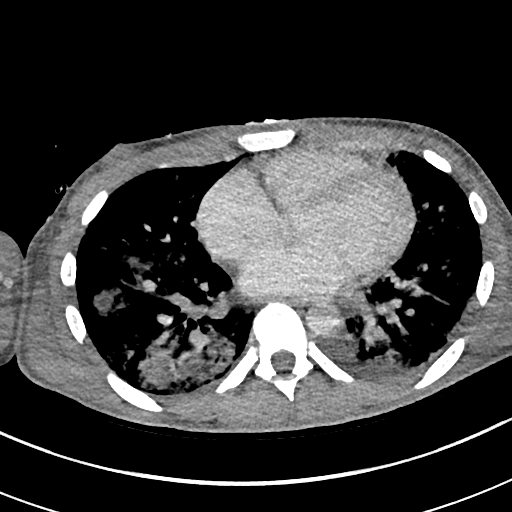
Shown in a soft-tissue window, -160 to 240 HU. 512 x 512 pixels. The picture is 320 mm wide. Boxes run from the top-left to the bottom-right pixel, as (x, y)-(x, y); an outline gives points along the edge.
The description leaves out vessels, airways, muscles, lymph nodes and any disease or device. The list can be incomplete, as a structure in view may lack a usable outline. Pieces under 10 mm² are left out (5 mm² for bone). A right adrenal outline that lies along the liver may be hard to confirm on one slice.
Axial CT image, boy, 16 years old, with contrast.
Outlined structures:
The right lung is at outline (220, 162) (232, 165) (203, 194) (189, 224) (210, 261) (229, 277) (231, 285) (216, 295) (207, 294) (208, 303) (196, 303) (178, 291) (163, 295) (185, 316) (180, 323) (185, 332) (185, 345) (181, 341) (184, 333) (180, 335) (174, 331) (174, 316) (157, 313) (155, 319) (163, 330) (144, 349) (135, 368) (136, 382) (132, 384) (111, 367) (86, 329) (76, 290) (76, 256) (80, 242) (108, 198) (130, 180) (152, 170) (202, 167) with a hole (166, 233) (171, 238) (168, 243) (161, 241) with a hole (125, 255) (137, 255) (144, 261) (153, 262) (151, 270) (144, 276) (158, 285) (154, 293) (135, 288) (135, 279) (123, 261) with a hole (200, 281) (208, 282) (206, 293) (197, 286) with a hole (112, 286) (122, 290) (126, 306) (101, 316) (91, 302) (93, 296); (188, 319)-(193, 326); outline (232, 309) (242, 310) (246, 314) (250, 314) (252, 316) (251, 325) (247, 335) (247, 340) (240, 353) (237, 353) (236, 351) (236, 344) (228, 336) (218, 331) (211, 323) (213, 320) (223, 319). Heart: outline (296, 150) (339, 152) (372, 160) (390, 169) (409, 195) (414, 222) (407, 243) (381, 274) (356, 289) (315, 296) (263, 293) (233, 278) (212, 258) (201, 239) (197, 226) (200, 205) (223, 176) (258, 156). Esophagus at outline (268, 295) (300, 296) (306, 298) (308, 300) (308, 303) (306, 305) (300, 306) (283, 301) (271, 301) (265, 298) (265, 296). Spinal canal at outline (279, 351) (286, 351) (291, 354) (293, 358) (293, 366) (289, 371) (280, 372) (273, 366) (273, 357). The left lung is at (346, 317)-(363, 334); (358, 345)-(375, 359); outline (400, 151) (421, 157) (453, 178) (467, 198) (479, 228) (482, 248) (475, 290) (459, 319) (447, 333) (445, 342) (416, 365) (399, 358) (378, 323) (382, 316) (388, 323) (396, 322) (395, 310) (402, 301) (398, 297) (381, 302) (371, 302) (367, 298) (372, 286) (386, 279) (398, 290) (409, 291) (414, 296) (422, 293) (417, 284) (400, 277) (393, 267) (404, 253) (417, 221) (411, 193) (397, 169) (388, 161) (391, 154). Bones at outline (68, 253) (71, 254) (75, 259) (75, 279) (72, 284) (66, 285) (62, 281) (60, 270) (62, 262) (66, 254); outline (68, 306) (72, 306) (78, 311) (84, 325) (85, 335) (80, 342) (76, 339) (68, 325) (65, 315) (66, 308); outline (102, 191) (104, 191) (107, 194) (105, 201) (96, 214) (86, 224) (83, 224) (82, 215) (84, 211) (96, 195); outline (111, 373) (133, 388) (144, 393) (152, 399) (161, 409) (159, 411) (147, 410) (138, 407) (124, 399) (110, 385) (107, 377); outline (276, 302) (285, 304) (296, 313) (306, 340) (312, 342) (329, 360) (350, 376) (351, 381) (332, 377) (307, 353) (306, 359) (312, 367) (296, 381) (293, 399) (290, 400) (274, 382) (278, 379) (290, 380) (296, 376) (292, 372) (296, 357) (291, 351) (280, 349) (270, 356) (275, 374) (268, 380) (255, 372) (260, 362) (258, 357) (236, 386) (220, 393) (216, 390) (251, 347) (256, 349) (255, 353) (259, 356) (260, 343) (254, 333) (254, 320) (268, 304); outline (284, 130) (291, 130) (293, 132) (293, 135) (286, 144) (280, 147) (259, 149) (256, 151) (246, 148) (238, 140) (239, 138) (247, 134) (276, 132); outline (459, 339) (463, 339) (464, 341) (463, 349) (452, 366) (444, 374) (426, 386) (421, 388) (415, 387) (424, 377) (426, 372) (434, 362) (455, 341); outline (425, 150) (434, 152) (443, 158) (449, 164) (450, 170) (444, 171) (429, 162) (424, 157); outline (472, 192) (476, 193) (480, 197) (486, 208) (486, 218) (481, 223) (475, 218) (470, 206) (469, 197); outline (486, 262) (490, 262) (493, 266) (494, 279) (488, 298) (482, 305) (476, 294) (476, 288) (480, 272) (483, 265). The skin surface is at outline (316, 116) (362, 116) (421, 124) (454, 140) (479, 165) (511, 213) (509, 359) (420, 401) (382, 415) (342, 425) (281, 433) (194, 433) (129, 423) (36, 385) (13, 364) (1, 364) (1, 232) (20, 244) (28, 242) (53, 211) (65, 189) (95, 161) (120, 144) (208, 126) (272, 123).